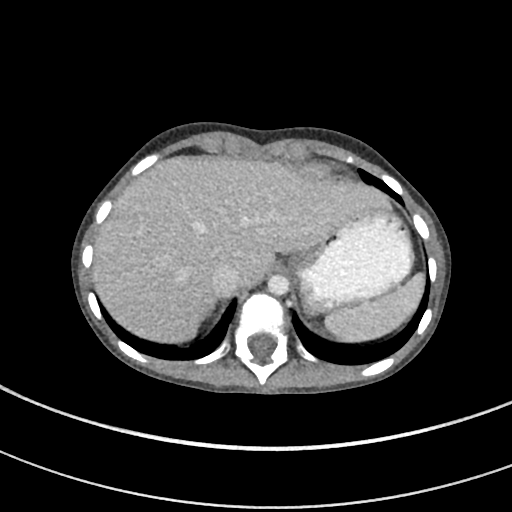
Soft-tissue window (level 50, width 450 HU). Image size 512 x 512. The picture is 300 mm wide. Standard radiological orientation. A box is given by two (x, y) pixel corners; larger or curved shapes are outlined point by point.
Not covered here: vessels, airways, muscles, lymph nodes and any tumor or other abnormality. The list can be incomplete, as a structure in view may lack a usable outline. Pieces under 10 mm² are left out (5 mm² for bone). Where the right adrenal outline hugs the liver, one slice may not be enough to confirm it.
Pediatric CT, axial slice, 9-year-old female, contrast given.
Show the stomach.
Outline (370, 208) (391, 210) (407, 225) (413, 248) (411, 271) (381, 295) (306, 318) (288, 271) (288, 257) (322, 242) (356, 214); 31.6 cm².
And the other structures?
Spinal canal: (247, 332)-(276, 357)
Right lung: outline (231, 304) (234, 304) (235, 309) (227, 325) (225, 334) (219, 344) (206, 355) (193, 359) (165, 359) (139, 351) (121, 339) (109, 323) (109, 319) (124, 332) (145, 344) (162, 349) (187, 348) (208, 335); 5.9 cm²
Left lung: outline (425, 295) (427, 300) (425, 309) (417, 327) (406, 342) (389, 355) (368, 363) (342, 364) (321, 359) (312, 354) (303, 345) (294, 328) (293, 318) (296, 316) (309, 331) (329, 342) (352, 346) (364, 346) (382, 342) (396, 335) (408, 324); outline (361, 171) (367, 172) (382, 181) (397, 195) (398, 199) (394, 198) (374, 185) (365, 182) (360, 175); 9.8 cm²
Heart: (295, 161)-(348, 181); 2.8 cm²
Liver: outline (178, 157) (280, 163) (305, 178) (338, 184) (364, 184) (382, 193) (391, 206) (359, 209) (320, 240) (294, 251) (276, 252) (273, 264) (257, 281) (240, 286) (212, 304) (191, 339) (175, 343) (155, 341) (132, 332) (110, 313) (94, 283) (93, 255) (100, 229) (123, 189) (155, 164); 108.3 cm²
Spleen: outline (418, 271) (422, 271) (425, 275) (421, 298) (413, 313) (394, 330) (374, 339) (341, 342) (333, 338) (325, 328) (323, 321) (329, 312) (379, 298) (403, 285); 12.3 cm²
Bones: (82, 246)-(92, 267); (88, 293)-(100, 318); (96, 201)-(111, 223); (118, 342)-(145, 362); (132, 155)-(157, 174); outline (226, 337) (229, 339) (230, 346) (230, 350) (226, 355) (223, 354) (208, 363) (196, 363) (197, 360) (216, 351) (221, 346); outline (257, 294) (265, 294) (279, 303) (282, 311) (282, 323) (278, 327) (280, 332) (286, 337) (287, 354) (286, 360) (262, 384) (236, 354) (236, 333) (240, 326) (243, 306) (247, 300) with a hole (262, 330) (272, 333) (278, 339) (277, 347) (271, 355) (273, 362) (265, 366) (249, 361) (252, 355) (246, 343) (249, 335); (299, 345)-(314, 360); (362, 358)-(393, 375); (382, 175)-(402, 193); (413, 214)-(428, 238); (418, 310)-(431, 333); (428, 258)-(436, 280)
Skin surface: outline (195, 122) (219, 122) (263, 130) (317, 127) (341, 132) (376, 151) (427, 202) (449, 245) (449, 284) (435, 328) (403, 366) (379, 381) (340, 391) (283, 395) (220, 393) (152, 377) (125, 363) (102, 342) (80, 307) (72, 280) (72, 249) (80, 224) (102, 189) (148, 141) (166, 130)